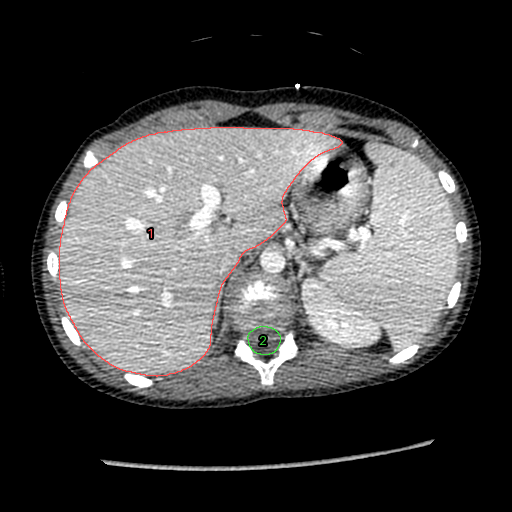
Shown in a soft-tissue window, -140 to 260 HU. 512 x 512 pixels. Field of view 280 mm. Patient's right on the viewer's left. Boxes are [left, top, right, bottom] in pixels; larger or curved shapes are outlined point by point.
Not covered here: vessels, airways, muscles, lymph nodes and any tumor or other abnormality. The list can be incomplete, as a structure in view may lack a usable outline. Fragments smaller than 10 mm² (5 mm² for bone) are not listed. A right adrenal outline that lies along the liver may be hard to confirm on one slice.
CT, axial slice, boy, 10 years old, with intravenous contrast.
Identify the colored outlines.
1: liver
2: spinal canal
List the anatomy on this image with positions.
Liver at outline 210,127 302,129 329,134 342,143 316,156 299,172 282,197 285,222 266,240 246,250 221,285 211,325 210,345 205,354 191,366 167,375 145,375 119,369 98,356 83,341 63,303 59,246 68,203 88,171 126,143 157,132; about 129.1 cm² on this slice. Spinal canal at [247, 326, 280, 354]. The stomach is at outline 340,148 353,151 365,165 369,181 365,208 360,217 341,232 314,240 302,239 294,231 291,221 288,206 291,186 313,160; about 17.0 cm² on this slice. Left adrenal gland: [296, 259, 312, 282]. Left kidney: outline 308,277 317,278 344,304 375,321 382,330 380,337 367,346 355,349 336,346 320,337 310,325 302,303 301,286 304,279; about 9.9 cm² on this slice. Spleen: outline 369,140 400,148 430,168 445,192 455,226 457,262 447,303 433,326 400,350 393,348 378,321 344,301 318,274 319,268 330,258 361,251 371,239 370,212 376,165 364,151; about 49.8 cm² on this slice. Skeleton at [47, 252, 58, 275]; [55, 201, 66, 222]; [62, 317, 79, 345]; [84, 152, 97, 167]; [125, 373, 151, 387]; outline 288,334 291,336 297,348 296,352 293,356 283,361 276,368 272,376 272,382 270,384 263,384 261,374 259,371 251,363 243,360 235,353 238,344 240,341 243,341 251,349 255,359 267,363 278,356 279,348; [390, 345, 417, 363]; [439, 171, 454, 192]; [448, 282, 460, 306]; [456, 222, 467, 242]. Outer skin contour: outline 189,86 239,90 319,86 349,92 399,112 446,155 461,175 473,203 479,227 481,261 477,287 465,321 443,351 403,377 354,391 321,397 265,399 238,407 205,409 159,409 122,401 86,384 63,363 42,325 32,286 32,245 46,198 90,134 143,100.